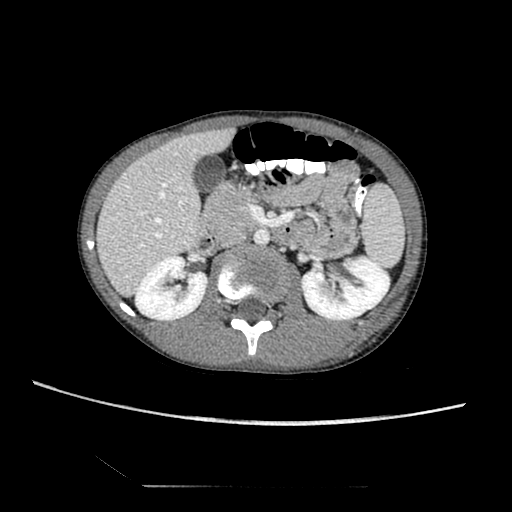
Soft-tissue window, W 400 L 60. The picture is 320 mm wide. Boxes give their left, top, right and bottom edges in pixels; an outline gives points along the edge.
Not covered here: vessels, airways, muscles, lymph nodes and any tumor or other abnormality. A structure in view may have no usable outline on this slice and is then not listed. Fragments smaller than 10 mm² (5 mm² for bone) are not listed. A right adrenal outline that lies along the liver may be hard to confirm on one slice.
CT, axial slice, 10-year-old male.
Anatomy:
| Label | Position |
|---|---|
| Liver | outline (225, 128) (234, 129) (226, 146) (200, 155) (193, 166) (192, 178) (199, 200) (199, 227) (192, 248) (156, 260) (139, 279) (132, 294) (122, 295) (108, 279) (97, 246) (100, 214) (112, 186) (133, 162) (151, 150) (183, 136) |
| Gallbladder | left=193, top=155, right=225, bottom=192 |
| Spleen | outline (378, 183) (386, 184) (392, 189) (405, 226) (403, 250) (396, 264) (389, 267) (379, 264) (369, 256) (364, 247) (360, 230) (360, 224) (364, 217) (364, 201) (371, 186) |
| Pancreas | left=204, top=184, right=261, bottom=234 |
| Duodenum | outline (202, 221) (206, 229) (215, 238) (216, 241) (215, 251) (207, 257) (201, 256) (196, 251) (194, 246) (200, 232); left=273, top=220, right=298, bottom=241 |
| Small intestine | outline (343, 161) (355, 162) (360, 167) (350, 197) (350, 206) (357, 220) (358, 241) (353, 250) (338, 257) (327, 257) (304, 250) (297, 242) (303, 219) (310, 218) (316, 228) (320, 228) (321, 218) (317, 208) (313, 204) (277, 206) (266, 203) (256, 195) (254, 183) (259, 175) (276, 169) (298, 176) (325, 176) (330, 164) |
| Large intestine | outline (263, 120) (283, 122) (341, 140) (355, 147) (360, 154) (354, 159) (327, 163) (324, 174) (317, 171) (298, 174) (276, 166) (253, 175) (233, 155) (231, 142) (241, 127); outline (368, 168) (370, 168) (371, 171) (378, 177) (379, 181) (371, 183) (369, 185) (362, 201) (360, 217) (355, 209) (355, 193) (358, 186) (355, 181) |
| Right kidney | outline (173, 255) (183, 259) (183, 269) (178, 277) (169, 277) (164, 282) (164, 288) (167, 289) (176, 283) (175, 299) (178, 301) (186, 293) (190, 276) (193, 273) (201, 272) (207, 277) (205, 290) (199, 304) (191, 312) (174, 319) (153, 319) (138, 310) (135, 303) (136, 291) (143, 277) (155, 264) |
| Left kidney | outline (354, 256) (365, 256) (388, 273) (390, 284) (386, 294) (371, 309) (353, 318) (338, 320) (316, 313) (304, 297) (301, 286) (303, 275) (308, 270) (322, 272) (328, 289) (337, 295) (345, 279) (355, 286) (362, 284) (357, 277) (345, 269) (342, 263) (345, 258) |
| Bones | left=120, top=303, right=134, bottom=315; outline (225, 268) (229, 268) (230, 269) (228, 270) (233, 273) (233, 275) (229, 279) (229, 284) (234, 290) (236, 291) (240, 287) (245, 285) (251, 286) (252, 292) (238, 299) (231, 299) (224, 295) (218, 288) (218, 280) (222, 270); outline (234, 318) (242, 319) (250, 326) (254, 326) (262, 320) (267, 320) (271, 323) (271, 329) (262, 332) (259, 335) (256, 343) (255, 352) (253, 354) (248, 353) (248, 341) (243, 332) (232, 327) (231, 321) |
| Skin surface | outline (225, 110) (302, 111) (345, 122) (384, 144) (414, 178) (423, 199) (427, 223) (427, 250) (421, 279) (397, 326) (383, 342) (357, 361) (330, 371) (297, 375) (189, 367) (171, 361) (145, 345) (114, 317) (90, 285) (78, 254) (77, 224) (82, 200) (97, 171) (116, 152) (146, 134) |